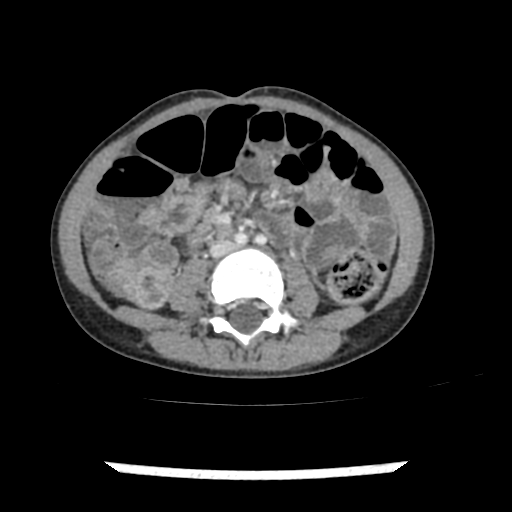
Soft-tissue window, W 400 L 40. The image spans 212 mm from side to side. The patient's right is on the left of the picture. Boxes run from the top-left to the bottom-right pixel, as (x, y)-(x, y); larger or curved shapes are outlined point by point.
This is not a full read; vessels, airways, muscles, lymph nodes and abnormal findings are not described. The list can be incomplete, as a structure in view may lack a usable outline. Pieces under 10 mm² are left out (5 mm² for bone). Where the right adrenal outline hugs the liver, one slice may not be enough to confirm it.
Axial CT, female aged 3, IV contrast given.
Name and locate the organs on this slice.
- Large intestine: outline (259, 101) (266, 102) (267, 106) (249, 119) (247, 140) (236, 158) (234, 175) (245, 190) (241, 197) (231, 199) (217, 194) (212, 180) (198, 173) (179, 175) (170, 172) (174, 180) (161, 201) (158, 222) (176, 246) (178, 264) (162, 307) (148, 309) (103, 288) (90, 269) (81, 231) (86, 201) (102, 170) (118, 156) (136, 154) (133, 146) (136, 136) (165, 120) (204, 113) (223, 103); (292, 203)-(316, 229); outline (335, 244) (346, 247) (362, 245) (388, 263) (389, 271) (384, 285) (372, 298) (361, 303) (344, 304) (331, 297) (325, 283) (328, 272) (326, 251) (329, 246)
- Small intestine: outline (201, 179) (211, 183) (215, 210) (224, 222) (232, 226) (232, 232) (222, 240) (214, 237) (215, 231) (212, 229) (203, 238) (203, 246) (195, 254) (186, 256) (182, 253) (174, 236) (161, 223) (160, 218) (166, 204) (174, 194) (184, 192); outline (269, 108) (294, 110) (323, 122) (344, 137) (374, 168) (385, 185) (395, 222) (396, 240) (391, 259) (364, 243) (331, 242) (324, 250) (325, 270) (312, 273) (293, 251) (274, 246) (253, 221) (252, 213) (263, 209) (289, 212) (291, 224) (305, 232) (319, 223) (302, 196) (286, 193) (275, 185) (254, 184) (236, 171) (239, 156) (249, 142) (252, 117)
- Bones: (211, 318)-(250, 343); outline (247, 249) (258, 250) (276, 265) (283, 284) (283, 294) (277, 309) (281, 314) (285, 313) (292, 318) (295, 321) (293, 324) (287, 327) (282, 323) (275, 332) (267, 330) (255, 332) (273, 312) (273, 308) (261, 298) (239, 297) (226, 303) (215, 301) (212, 281) (218, 265) (230, 254)
- Skin surface: outline (263, 87) (290, 88) (317, 98) (379, 140) (411, 174) (427, 203) (434, 233) (431, 272) (416, 310) (397, 334) (370, 353) (326, 371) (294, 377) (235, 379) (194, 375) (137, 361) (104, 346) (73, 317) (54, 273) (51, 225) (65, 187) (106, 138) (154, 102) (187, 90) (210, 90) (235, 98)